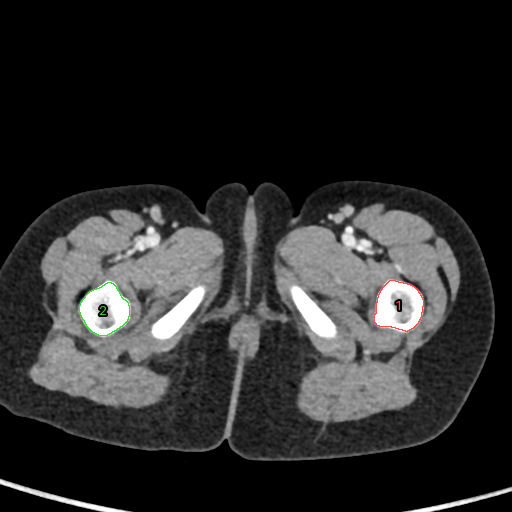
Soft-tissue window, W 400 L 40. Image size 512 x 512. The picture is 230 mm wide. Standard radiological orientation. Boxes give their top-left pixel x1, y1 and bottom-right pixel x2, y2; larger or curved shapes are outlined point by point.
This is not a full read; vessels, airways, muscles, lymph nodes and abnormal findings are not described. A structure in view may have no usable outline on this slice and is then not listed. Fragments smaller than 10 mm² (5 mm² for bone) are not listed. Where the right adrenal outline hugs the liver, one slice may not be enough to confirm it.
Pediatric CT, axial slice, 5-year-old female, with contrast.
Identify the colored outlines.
1: left proximal femur
2: right proximal femur
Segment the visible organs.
The right proximal femur is at x1=79 y1=282 x2=129 y2=335. Left proximal femur: x1=373 y1=280 x2=423 y2=331. Other bones at outline [198, 287, 203, 288, 203, 295, 199, 303, 181, 326, 169, 337, 156, 337, 152, 333, 152, 327, 154, 324, 177, 305, 193, 289]; outline [294, 286, 300, 288, 329, 318, 335, 327, 335, 333, 333, 336, 321, 336, 310, 327, 297, 307, 292, 296, 291, 289]. The skin surface is at outline [350, 180, 408, 186, 441, 199, 468, 225, 485, 260, 494, 303, 489, 351, 461, 410, 434, 438, 405, 449, 372, 455, 307, 461, 260, 461, 226, 449, 182, 453, 109, 445, 71, 435, 1, 408, 1, 258, 28, 226, 54, 203, 86, 190, 132, 184, 165, 185, 202, 198, 230, 184, 272, 185, 292, 196, 303, 196, 324, 185].